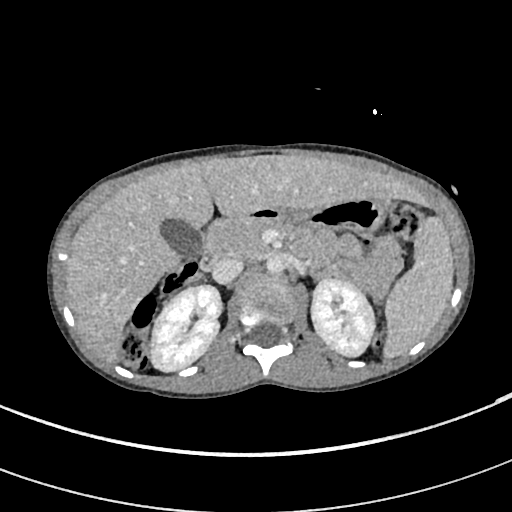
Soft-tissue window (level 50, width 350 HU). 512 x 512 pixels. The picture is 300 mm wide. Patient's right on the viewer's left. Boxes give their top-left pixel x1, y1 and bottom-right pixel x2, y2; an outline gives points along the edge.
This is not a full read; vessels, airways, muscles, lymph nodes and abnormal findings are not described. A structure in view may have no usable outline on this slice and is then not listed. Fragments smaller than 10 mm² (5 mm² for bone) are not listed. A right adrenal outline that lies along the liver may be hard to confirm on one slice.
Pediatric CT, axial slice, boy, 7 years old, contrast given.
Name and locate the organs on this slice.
[{"structure": "liver", "location": ["outline [260, 155, 317, 158, 387, 174, 411, 186, 429, 205, 392, 197, 358, 196, 310, 207, 259, 205, 237, 215, 221, 213, 214, 202, 212, 214, 203, 225, 181, 215, 164, 215, 156, 224, 156, 232, 179, 261, 157, 280, 128, 316, 121, 330, 116, 360, 109, 362, 94, 353, 77, 329, 67, 295, 69, 253, 83, 222, 112, 195, 148, 176, 200, 162]"]},
{"structure": "large intestine", "location": ["outline [190, 258, 197, 260, 199, 275, 159, 301, 147, 336, 149, 356, 147, 367, 141, 370, 127, 367, 120, 360, 120, 345, 134, 310, 172, 268]", "x1=371 y1=333 x2=382 y2=348", "outline [391, 202, 402, 202, 408, 204, 423, 213, 424, 219, 421, 231, 411, 241, 404, 239, 400, 235, 394, 235, 390, 230, 389, 205]"]},
{"structure": "right kidney", "location": ["outline [198, 285, 212, 286, 219, 293, 221, 310, 216, 319, 219, 329, 208, 347, 190, 364, 175, 371, 161, 371, 152, 364, 150, 354, 154, 322, 169, 300, 183, 290]"]},
{"structure": "gallbladder", "location": ["outline [167, 216, 178, 216, 185, 218, 195, 224, 201, 230, 204, 237, 204, 244, 199, 252, 190, 256, 182, 256, 173, 252, 166, 246, 158, 232, 158, 224, 163, 218]"]},
{"structure": "duodenum", "location": ["outline [238, 216, 240, 216, 246, 221, 229, 222, 222, 224, 217, 228, 214, 235, 214, 242, 221, 255, 208, 271, 203, 270, 201, 268, 201, 263, 206, 250, 206, 239, 210, 224, 217, 219, 234, 218]", "x1=290 y1=241 x2=308 y2=257"]},
{"structure": "pancreas", "location": ["outline [252, 219, 284, 222, 285, 226, 281, 230, 267, 228, 261, 233, 262, 240, 271, 246, 271, 249, 267, 252, 253, 252, 240, 256, 225, 255, 216, 242, 218, 229, 227, 224, 244, 223]"]},
{"structure": "stomach", "location": ["outline [355, 198, 369, 198, 382, 205, 384, 218, 378, 228, 373, 230, 326, 228, 275, 219, 245, 218, 243, 216, 247, 211, 260, 207, 275, 208, 288, 216, 297, 216, 324, 206]"]},
{"structure": "spinal canal", "location": ["outline [262, 321, 272, 322, 279, 328, 279, 337, 276, 342, 272, 345, 259, 345, 254, 341, 252, 337, 252, 330, 254, 326]"]},
{"structure": "small intestine", "location": ["outline [297, 226, 313, 230, 330, 229, 336, 236, 347, 232, 393, 236, 400, 246, 403, 267, 393, 279, 383, 303, 374, 303, 369, 293, 347, 279, 328, 276, 315, 281, 309, 273, 312, 263, 309, 248, 305, 242, 295, 239, 293, 235]"]},
{"structure": "left kidney", "location": ["outline [327, 278, 344, 280, 353, 284, 365, 296, 372, 309, 375, 319, 372, 337, 364, 351, 355, 357, 346, 357, 335, 352, 318, 335, 313, 324, 312, 296, 318, 283]"]},
{"structure": "spleen", "location": ["outline [431, 216, 442, 221, 451, 247, 452, 278, 447, 300, 436, 322, 418, 341, 403, 352, 387, 358, 383, 356, 388, 331, 385, 304, 395, 283, 414, 265, 415, 241, 422, 233, 425, 220]"]},
{"structure": "bones", "location": ["x1=60 y1=255 x2=67 y2=260", "x1=64 y1=307 x2=73 y2=325", "x1=116 y1=366 x2=132 y2=377", "x1=179 y1=366 x2=197 y2=376", "x1=242 y1=314 x2=258 y2=325", "outline [289, 343, 292, 347, 291, 352, 287, 355, 280, 356, 274, 360, 266, 374, 264, 374, 262, 367, 255, 356, 247, 355, 243, 352, 243, 349, 249, 344, 257, 345, 261, 348, 267, 349, 282, 344, 286, 346]", "x1=349 y1=361 x2=363 y2=367", "x1=410 y1=342 x2=424 y2=354", "x1=451 y1=289 x2=460 y2=305"]},
{"structure": "skin surface", "location": ["outline [303, 142, 348, 146, 378, 154, 426, 175, 447, 189, 456, 200, 473, 243, 473, 286, 460, 322, 438, 348, 397, 375, 354, 389, 316, 392, 261, 385, 205, 399, 170, 398, 127, 389, 101, 376, 79, 358, 52, 313, 46, 267, 58, 223, 89, 187, 126, 166, 171, 152, 226, 144]"]}]